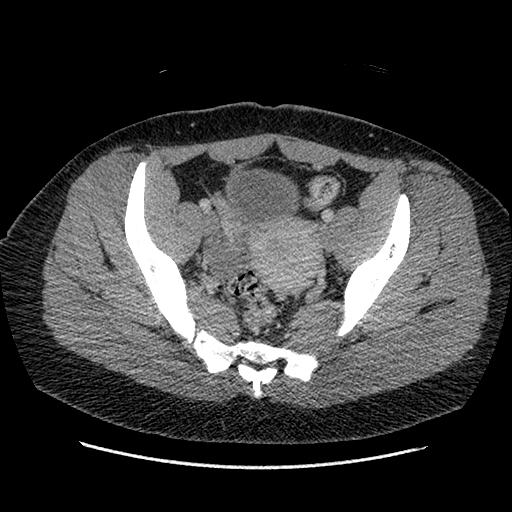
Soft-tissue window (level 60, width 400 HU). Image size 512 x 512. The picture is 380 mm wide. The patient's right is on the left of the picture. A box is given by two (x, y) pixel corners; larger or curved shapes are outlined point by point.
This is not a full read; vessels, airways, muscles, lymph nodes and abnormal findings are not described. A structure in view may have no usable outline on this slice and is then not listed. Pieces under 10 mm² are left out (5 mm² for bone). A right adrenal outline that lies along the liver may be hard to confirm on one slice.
Pediatric CT, axial slice, 14-year-old girl, with intravenous and oral contrast.
Outlined structures:
- Small bowel: outline (216, 192) (219, 192) (227, 202) (227, 212) (229, 220) (227, 224) (224, 223) (214, 202) (214, 195)
- Large bowel: outline (249, 264) (253, 267) (257, 276) (265, 285) (275, 308) (275, 315) (269, 323) (254, 328) (248, 328) (243, 325) (242, 302) (234, 295) (226, 293) (223, 288) (223, 285) (229, 279) (237, 276); (304, 176)-(339, 211)
- Bladder: outline (246, 169) (270, 170) (289, 179) (299, 190) (301, 204) (287, 215) (263, 220) (257, 224) (253, 228) (243, 264) (232, 273) (219, 275) (213, 271) (207, 239) (226, 239) (232, 234) (227, 183) (232, 176)
- Uterus with cervix: outline (282, 218) (305, 220) (313, 228) (321, 244) (322, 264) (319, 274) (313, 284) (297, 293) (285, 293) (269, 285) (251, 256) (250, 243) (257, 227) (265, 222)
- Bone: outline (141, 162) (145, 163) (146, 230) (155, 246) (175, 262) (183, 280) (186, 307) (195, 323) (190, 342) (171, 326) (159, 310) (127, 243) (124, 223) (127, 199) (133, 175); outline (202, 330) (226, 346) (253, 342) (272, 348) (283, 348) (298, 355) (309, 355) (317, 363) (311, 371) (309, 379) (305, 381) (286, 374) (284, 369) (288, 361) (284, 356) (270, 361) (254, 363) (244, 355) (237, 354) (224, 370) (210, 372) (205, 361) (198, 355) (193, 346) (196, 335); outline (241, 364) (250, 367) (257, 372) (267, 368) (273, 368) (276, 372) (275, 375) (267, 383) (263, 383) (261, 381) (259, 382) (260, 393) (257, 396) (254, 393) (255, 390) (253, 388) (253, 382) (244, 379) (240, 375) (238, 367); outline (403, 194) (407, 198) (410, 210) (410, 233) (403, 259) (388, 278) (372, 305) (366, 310) (368, 315) (365, 314) (358, 320) (360, 323) (356, 323) (349, 331) (339, 335) (345, 319) (345, 290) (349, 279) (354, 270) (363, 261) (373, 257) (385, 243) (395, 206)
- Body surface (skin): outline (235, 102) (269, 106) (301, 104) (371, 122) (442, 154) (502, 204) (510, 219) (510, 293) (487, 363) (470, 394) (457, 409) (406, 429) (354, 441) (301, 445) (205, 443) (140, 433) (107, 423) (55, 399) (34, 382) (18, 349) (1, 293) (1, 236) (41, 188) (68, 161) (94, 142) (159, 114)